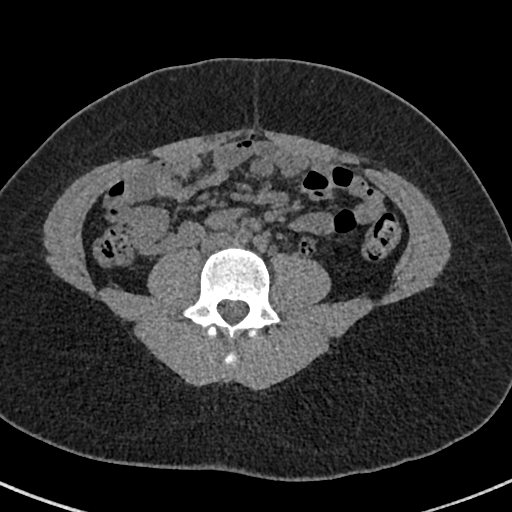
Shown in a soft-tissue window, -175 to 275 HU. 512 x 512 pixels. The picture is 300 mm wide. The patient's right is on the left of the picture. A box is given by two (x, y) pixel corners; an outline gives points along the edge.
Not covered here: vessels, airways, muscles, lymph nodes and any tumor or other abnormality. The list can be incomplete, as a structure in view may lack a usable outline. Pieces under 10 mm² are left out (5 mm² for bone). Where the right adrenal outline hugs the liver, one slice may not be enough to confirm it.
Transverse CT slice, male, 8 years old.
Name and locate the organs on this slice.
| Organ or tissue | Where |
|---|---|
| Large intestine | (92, 225)-(135, 268); (299, 235)-(316, 256); (360, 210)-(401, 263); about 11.2 cm² on this slice |
| Small intestine | outline (243, 139) (271, 142) (304, 159) (345, 165) (382, 194) (385, 206) (373, 219) (344, 235) (319, 237) (290, 229) (278, 221) (258, 230) (244, 226) (217, 229) (206, 233) (194, 245) (183, 245) (156, 255) (140, 253) (123, 226) (104, 218) (104, 192) (118, 177) (159, 160) (204, 152); about 72.3 cm² on this slice |
| Skeleton | outline (230, 248) (251, 252) (263, 262) (269, 279) (268, 303) (279, 320) (259, 328) (238, 328) (231, 336) (227, 327) (215, 323) (203, 326) (184, 314) (200, 297) (201, 273) (207, 260) (213, 254) with a hole (225, 298) (243, 300) (250, 307) (249, 313) (233, 327) (228, 325) (216, 310) (217, 303); (208, 327)-(215, 335) |
| Outer skin contour | outline (214, 58) (286, 58) (358, 74) (390, 90) (423, 113) (469, 163) (510, 230) (511, 238) (510, 395) (474, 432) (427, 457) (380, 471) (321, 481) (278, 481) (225, 471) (142, 468) (95, 461) (49, 445) (1, 421) (1, 184) (65, 121) (98, 98) (154, 70) |